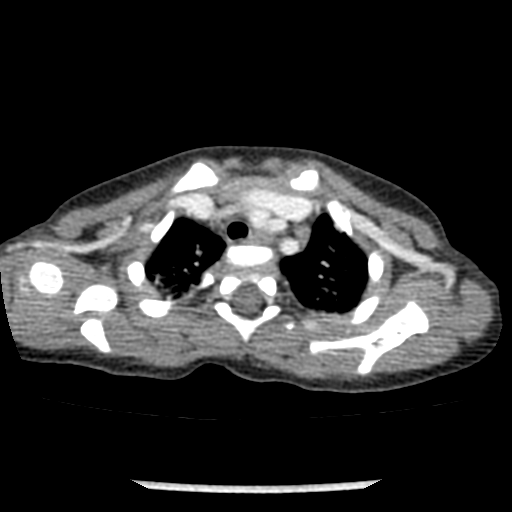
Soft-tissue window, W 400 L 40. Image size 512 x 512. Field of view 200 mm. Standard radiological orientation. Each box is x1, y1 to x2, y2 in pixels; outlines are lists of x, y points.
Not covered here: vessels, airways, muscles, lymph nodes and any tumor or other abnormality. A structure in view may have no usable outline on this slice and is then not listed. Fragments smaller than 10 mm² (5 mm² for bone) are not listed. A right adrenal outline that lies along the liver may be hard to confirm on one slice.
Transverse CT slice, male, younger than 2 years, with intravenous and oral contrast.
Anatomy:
The right lung is at outline [180, 216, 191, 218, 211, 229, 221, 237, 225, 246, 220, 259, 204, 274, 194, 289, 174, 296, 160, 291, 147, 278, 145, 263, 150, 252]. Spinal canal: x1=235 y1=287 x2=261 y2=313. Esophagus: x1=252 y1=232 x2=270 y2=244. Left lung: outline [326, 217, 334, 229, 345, 236, 366, 260, 363, 288, 356, 302, 343, 310, 302, 302, 282, 269, 282, 262, 286, 258, 295, 256, 306, 248, 315, 224]. Skeleton: outline [37, 262, 52, 264, 59, 269, 61, 273, 62, 284, 55, 293, 42, 292, 31, 282, 30, 271, 32, 266]; outline [94, 285, 102, 285, 112, 289, 116, 297, 115, 305, 107, 311, 84, 310, 79, 313, 74, 313, 75, 305, 82, 292, 90, 286]; x1=81 y1=319 x2=109 y2=351; x1=127 y1=262 x2=144 y2=286; x1=140 y1=299 x2=170 y2=317; x1=151 y1=212 x2=173 y2=241; outline [196, 163, 202, 163, 207, 166, 217, 178, 216, 183, 211, 186, 174, 191, 173, 189, 176, 184]; outline [219, 303, 227, 304, 234, 315, 240, 319, 249, 321, 253, 321, 260, 318, 263, 315, 265, 309, 269, 306, 276, 306, 279, 308, 279, 310, 275, 315, 258, 324, 245, 339, 232, 323, 219, 314, 215, 308, 215, 306]; x1=220 y1=276 x2=240 y2=294; outline [232, 246, 264, 247, 271, 251, 271, 257, 262, 263, 257, 263, 253, 265, 234, 264, 229, 260, 227, 255, 228, 250]; x1=251 y1=276 x2=275 y2=295; x1=290 y1=170 x2=317 y2=190; outline [410, 301, 414, 302, 427, 318, 427, 330, 413, 333, 400, 344, 382, 353, 372, 364, 369, 371, 365, 373, 358, 371, 358, 367, 365, 354, 365, 350, 361, 347, 328, 348, 314, 353, 310, 349, 312, 342, 333, 342, 367, 335, 378, 329, 387, 319, 403, 309]; x1=327 y1=201 x2=351 y2=234; x1=352 y1=296 x2=378 y2=323; x1=368 y1=252 x2=383 y2=281. Outer skin contour: outline [215, 145, 269, 145, 313, 150, 376, 174, 416, 196, 434, 213, 451, 240, 495, 286, 500, 302, 500, 325, 489, 351, 475, 363, 453, 373, 408, 387, 370, 393, 315, 391, 254, 381, 215, 368, 171, 379, 130, 377, 28, 357, 18, 346, 1, 309, 4, 304, 0, 282, 1, 239, 39, 222, 75, 194, 100, 182, 173, 154].